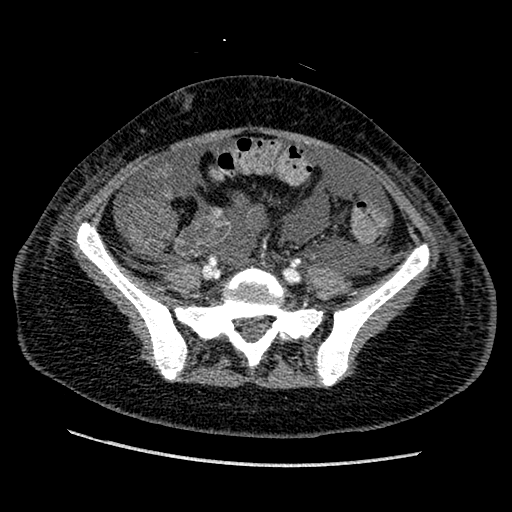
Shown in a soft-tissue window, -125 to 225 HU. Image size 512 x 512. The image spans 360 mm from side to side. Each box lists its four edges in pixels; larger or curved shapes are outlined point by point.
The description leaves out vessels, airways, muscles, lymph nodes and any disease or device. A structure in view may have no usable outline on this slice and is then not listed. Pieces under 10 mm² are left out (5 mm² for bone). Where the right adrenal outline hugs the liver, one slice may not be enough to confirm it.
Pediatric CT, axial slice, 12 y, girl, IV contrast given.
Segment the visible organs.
Small intestine: outline (237, 190) (245, 192) (253, 204) (259, 203) (269, 221) (268, 225) (256, 234) (248, 260) (241, 265) (228, 265) (216, 254) (196, 259) (182, 257) (176, 250) (176, 238) (180, 231) (194, 220) (198, 204) (204, 200) (212, 206) (227, 208) (232, 203) (232, 193); 21.8 cm²
Large intestine: outline (135, 202) (158, 204) (169, 208) (175, 214) (177, 221) (175, 235) (167, 249) (160, 255) (148, 257) (137, 254) (128, 245) (115, 225) (114, 218) (117, 211) (123, 206); outline (238, 137) (280, 137) (296, 143) (312, 166) (309, 181) (304, 185) (294, 186) (273, 174) (248, 174) (222, 181) (213, 179) (210, 175) (210, 168) (217, 153) (227, 148); left=351, top=199, right=386, bottom=244; 37.7 cm²
Bones: outline (84, 223) (94, 229) (103, 248) (119, 271) (144, 294) (167, 308) (175, 329) (185, 344) (185, 362) (172, 379) (162, 373) (156, 362) (149, 330) (138, 309) (80, 248) (77, 236); outline (228, 299) (250, 304) (276, 305) (278, 309) (288, 313) (299, 310) (320, 311) (321, 319) (307, 336) (300, 335) (294, 338) (285, 332) (282, 336) (278, 331) (258, 362) (250, 365) (244, 352) (225, 332) (220, 332) (211, 338) (202, 337) (191, 326) (180, 320) (175, 312) (176, 308) (185, 310) (190, 307) (221, 306) with a hole (265, 313) (274, 318) (274, 324) (257, 342) (247, 343) (234, 332) (232, 322) (236, 317) (257, 317); outline (247, 269) (256, 269) (268, 273) (280, 285) (282, 288) (282, 293) (278, 296) (274, 296) (273, 293) (271, 294) (266, 284) (257, 283) (254, 281) (248, 282) (244, 280) (233, 288) (229, 287) (232, 279) (237, 274); outline (423, 245) (428, 250) (426, 265) (369, 315) (351, 343) (345, 370) (333, 383) (325, 384) (318, 370) (320, 366) (317, 357) (321, 345) (332, 332) (334, 314) (354, 306) (380, 288) (400, 270) (412, 253)
Skin surface: outline (242, 74) (298, 80) (348, 102) (403, 148) (453, 207) (489, 272) (497, 307) (495, 336) (485, 367) (456, 396) (413, 419) (371, 431) (309, 439) (235, 437) (165, 427) (116, 413) (52, 381) (25, 359) (16, 334) (12, 289) (14, 263) (20, 248) (65, 178) (96, 147) (160, 98) (195, 82)